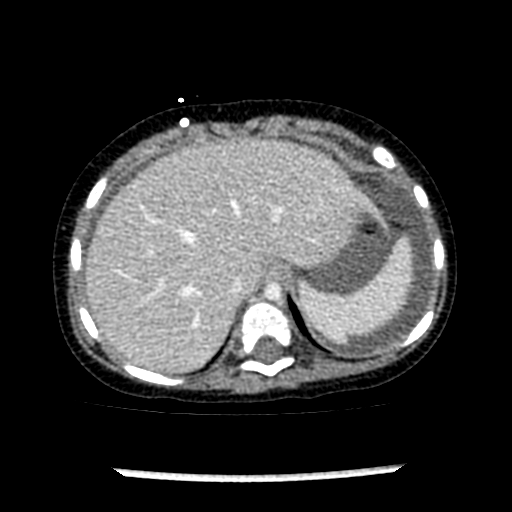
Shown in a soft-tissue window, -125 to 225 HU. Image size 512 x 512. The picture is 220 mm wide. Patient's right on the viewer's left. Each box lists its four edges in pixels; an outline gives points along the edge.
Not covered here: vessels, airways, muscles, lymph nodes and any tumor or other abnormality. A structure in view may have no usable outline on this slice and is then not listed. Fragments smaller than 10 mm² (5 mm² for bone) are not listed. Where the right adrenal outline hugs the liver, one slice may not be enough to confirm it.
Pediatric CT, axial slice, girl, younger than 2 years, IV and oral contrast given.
Outlined structures:
Spinal canal at left=254, top=336, right=281, bottom=362. Left lung at left=292, top=306, right=300, bottom=322. The esophagus is at left=267, top=260, right=292, bottom=281. The liver is at outline (248, 139) (286, 140) (327, 154) (338, 163) (353, 185) (369, 198) (386, 226) (369, 213) (359, 211) (349, 237) (331, 261) (307, 269) (285, 259) (270, 259) (260, 279) (240, 300) (224, 340) (200, 368) (184, 372) (157, 372) (132, 363) (102, 333) (88, 300) (86, 261) (100, 217) (134, 177) (158, 160) (188, 148). Spleen at outline (403, 236) (409, 240) (412, 281) (398, 312) (371, 333) (349, 334) (348, 340) (342, 344) (322, 335) (312, 325) (302, 306) (299, 279) (304, 279) (316, 291) (336, 294) (354, 292) (377, 273) (396, 241). Bones at left=72, top=243, right=79, bottom=266; left=80, top=308, right=97, bottom=337; left=86, top=179, right=105, bottom=208; left=125, top=365, right=181, bottom=385; left=241, top=358, right=293, bottom=375; left=242, top=303, right=290, bottom=352; left=373, top=147, right=394, bottom=167; left=404, top=311, right=432, bottom=344; left=415, top=188, right=426, bottom=205; left=435, top=243, right=442, bottom=265. Skin surface: outline (279, 100) (326, 104) (361, 116) (403, 144) (429, 175) (451, 223) (457, 261) (453, 301) (435, 342) (413, 366) (384, 383) (311, 398) (289, 396) (269, 401) (197, 403) (131, 395) (103, 383) (76, 358) (66, 342) (58, 320) (52, 276) (58, 221) (79, 174) (117, 136) (159, 112) (182, 106) (218, 107) (239, 102).